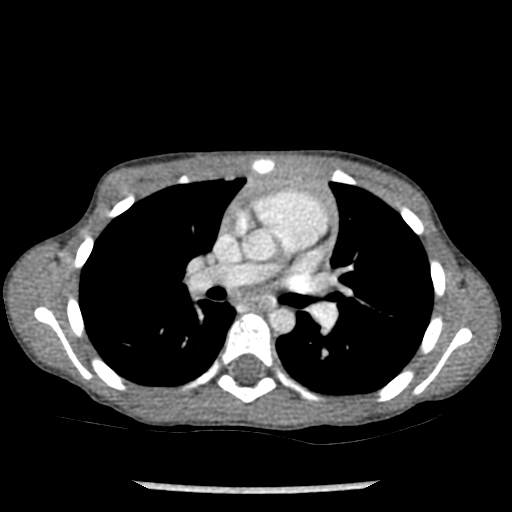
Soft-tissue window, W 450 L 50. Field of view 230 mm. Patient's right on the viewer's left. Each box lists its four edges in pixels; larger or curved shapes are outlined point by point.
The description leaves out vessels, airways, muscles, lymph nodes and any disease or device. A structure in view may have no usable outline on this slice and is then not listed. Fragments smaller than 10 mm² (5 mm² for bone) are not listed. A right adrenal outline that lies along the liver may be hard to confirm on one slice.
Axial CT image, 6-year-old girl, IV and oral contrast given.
Outlined structures:
- Right lung: outline (239, 179) (243, 184) (225, 206) (211, 248) (199, 252) (185, 264) (179, 282) (187, 290) (198, 328) (206, 316) (199, 303) (202, 300) (227, 303) (235, 311) (217, 354) (204, 371) (176, 385) (146, 385) (121, 375) (93, 344) (80, 308) (82, 269) (95, 242) (115, 218) (157, 192) (180, 184); left=208, top=288, right=225, bottom=299
- Heart: outline (271, 192) (299, 192) (315, 200) (328, 215) (329, 244) (318, 272) (310, 281) (286, 287) (251, 288) (236, 282) (223, 271) (217, 257) (217, 241) (226, 219) (235, 208)
- Spinal canal: outline (244, 354) (254, 355) (261, 364) (260, 376) (254, 382) (240, 382) (233, 375) (232, 368) (235, 360)
- Esophagus: outline (260, 294) (269, 295) (273, 297) (277, 303) (276, 305) (265, 311) (240, 311) (234, 305) (234, 301) (236, 298)
- Left lung: outline (334, 182) (368, 192) (400, 216) (425, 253) (433, 291) (429, 319) (411, 357) (385, 384) (365, 392) (316, 391) (289, 373) (276, 348) (277, 340) (296, 327) (299, 312) (309, 316) (318, 326) (321, 336) (330, 334) (340, 317) (340, 299) (332, 301) (327, 297) (335, 292) (381, 313) (341, 281) (342, 276) (355, 270) (359, 251) (357, 249) (345, 265) (332, 264) (340, 232) (340, 210) (331, 187) with a hole (323, 345) (330, 355) (322, 362) (317, 358)
- Skeleton: outline (39, 307) (44, 307) (52, 313) (77, 360) (91, 375) (88, 379) (80, 373) (71, 360) (59, 336) (53, 328) (49, 324) (44, 323) (36, 318) (34, 312); left=67, top=299, right=82, bottom=335; left=74, top=237, right=92, bottom=266; left=93, top=360, right=123, bottom=389; left=109, top=196, right=133, bottom=215; left=196, top=363, right=218, bottom=383; outline (224, 375) (229, 376) (238, 387) (242, 388) (254, 388) (261, 380) (265, 378) (270, 378) (275, 384) (275, 386) (269, 391) (256, 397) (251, 401) (245, 402) (220, 386) (218, 382) (220, 378); outline (251, 313) (259, 317) (265, 323) (268, 330) (271, 364) (266, 365) (255, 354) (249, 352) (242, 353) (227, 363) (224, 363) (222, 356) (226, 351) (229, 333) (233, 325) (237, 321) (241, 323) (243, 321) (242, 317); left=253, top=159, right=273, bottom=173; left=278, top=372, right=298, bottom=388; left=332, top=170, right=354, bottom=183; left=381, top=372, right=412, bottom=400; left=402, top=208, right=423, bottom=233; outline (462, 328) (467, 328) (470, 331) (472, 335) (470, 339) (467, 342) (453, 349) (433, 379) (419, 393) (415, 393) (414, 390) (416, 387) (425, 380) (434, 370) (455, 337) (455, 335); left=422, top=319, right=442, bottom=352; left=431, top=262, right=445, bottom=294
- Outer skin contour: outline (290, 149) (338, 150) (371, 158) (407, 176) (426, 195) (449, 237) (489, 284) (499, 308) (499, 330) (493, 349) (481, 370) (462, 389) (449, 397) (418, 405) (388, 419) (356, 426) (287, 431) (159, 426) (137, 421) (99, 403) (74, 385) (42, 369) (24, 352) (1, 302) (1, 281) (27, 250) (65, 230) (82, 215) (96, 186) (108, 171) (129, 160) (172, 152)